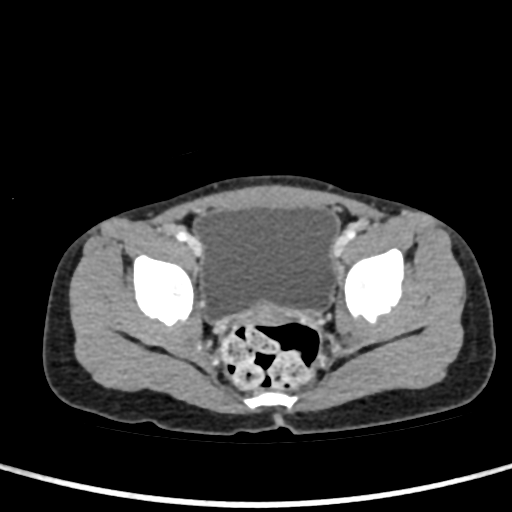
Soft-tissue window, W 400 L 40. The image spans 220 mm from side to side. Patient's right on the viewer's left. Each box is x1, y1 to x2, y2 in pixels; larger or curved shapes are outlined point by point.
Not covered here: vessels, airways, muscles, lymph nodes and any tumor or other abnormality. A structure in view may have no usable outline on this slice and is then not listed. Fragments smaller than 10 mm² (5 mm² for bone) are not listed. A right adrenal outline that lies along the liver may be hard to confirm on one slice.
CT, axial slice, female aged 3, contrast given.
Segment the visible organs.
| Organ or tissue | Where |
|---|---|
| Urinary bladder | outline [247, 204, 320, 205, 339, 216, 341, 228, 333, 243, 336, 292, 325, 311, 305, 313, 260, 302, 219, 323, 206, 322, 199, 285, 202, 247, 191, 223, 204, 212] |
| Rectum | outline [283, 319, 311, 321, 321, 332, 321, 350, 311, 379, 299, 389, 289, 391, 237, 388, 222, 367, 220, 345, 223, 338, 241, 322] |
| Uterus and cervix | outline [262, 303, 277, 307, 287, 312, 295, 313, 297, 316, 277, 319, 260, 319, 244, 321, 237, 320, 238, 316, 250, 311] |
| Bones | outline [142, 256, 174, 264, 186, 274, 193, 294, 191, 309, 186, 317, 167, 324, 147, 315, 140, 308, 134, 287, 134, 264]; x1=248 y1=393 x2=292 y2=406; outline [390, 250, 398, 251, 403, 262, 403, 277, 398, 300, 388, 311, 371, 321, 352, 313, 346, 302, 345, 294, 346, 279, 350, 270, 361, 260] |
| Skin surface | outline [264, 174, 315, 178, 355, 192, 400, 202, 444, 222, 465, 241, 485, 282, 495, 336, 495, 357, 489, 378, 468, 403, 428, 417, 337, 433, 302, 435, 273, 431, 251, 435, 196, 435, 105, 419, 69, 405, 54, 392, 44, 371, 42, 338, 52, 280, 65, 252, 87, 230, 121, 212, 212, 182] |